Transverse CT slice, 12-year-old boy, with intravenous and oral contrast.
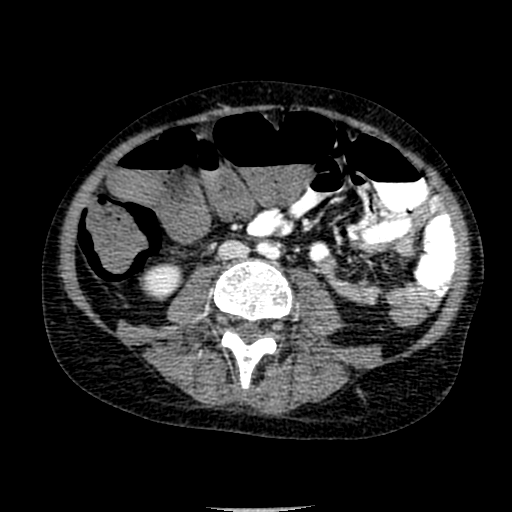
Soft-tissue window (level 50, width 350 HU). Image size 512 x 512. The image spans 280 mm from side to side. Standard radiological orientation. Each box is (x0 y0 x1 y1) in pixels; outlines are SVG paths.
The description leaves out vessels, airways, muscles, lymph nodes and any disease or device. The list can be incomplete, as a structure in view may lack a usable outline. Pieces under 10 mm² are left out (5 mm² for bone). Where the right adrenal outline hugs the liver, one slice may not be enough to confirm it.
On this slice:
The small bowel is at outline M357 131L385 139L401 148L427 176L447 209L455 236L456 265L446 296L434 305L397 308L361 303L345 296L329 283L309 256V249L316 242H323L329 247L338 269L349 278L376 283L399 280L404 274V262L395 252L369 257L353 253L343 245L337 228L346 218L341 205L324 210L281 237L259 236L246 229L254 214L280 209L298 200L306 190L314 166L342 137Z. The large bowel is at outline M278 108L322 114L332 119L340 131L324 154L312 164L303 189L295 200L278 207L257 208L244 219H218L204 236L190 242L183 243L165 236L157 253L137 274L126 280L107 281L90 269L76 238L78 220L93 191L120 157L173 126Z; outline M391 307L401 308L419 314L425 319L414 327H401L390 320L388 311Z. Right kidney: outline M162 264H172L176 266L181 274V280L174 291L168 297L164 299H156L145 292L142 286V279L149 269L154 266Z. Bone: outline M243 262H262L272 266L280 273L291 293V306L287 313L280 317L248 319L223 311L216 304L214 290L218 280L226 271Z; outline M228 332L236 335L247 347L263 338H270L275 343L274 350L271 352L264 353L257 361L251 372L249 382L245 387L243 386L240 379V369L233 351L222 342L224 335Z. Body surface (skin) at outline M244 80L317 85L376 102L408 122L434 146L469 202L483 248L484 272L479 301L453 385L431 412L407 427L367 439L302 440L168 425L133 415L90 395L70 379L54 356L42 312V257L54 213L74 178L110 139L148 111L196 90Z.